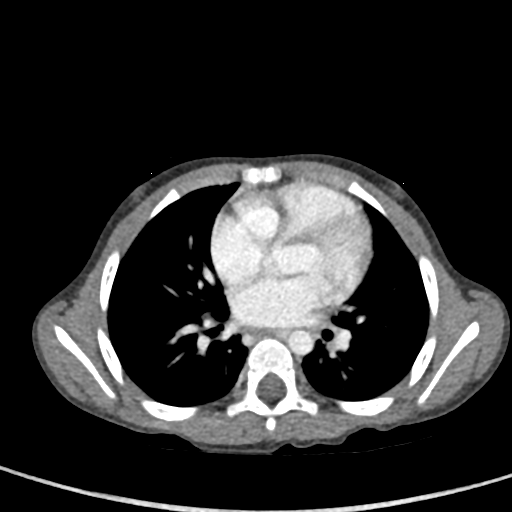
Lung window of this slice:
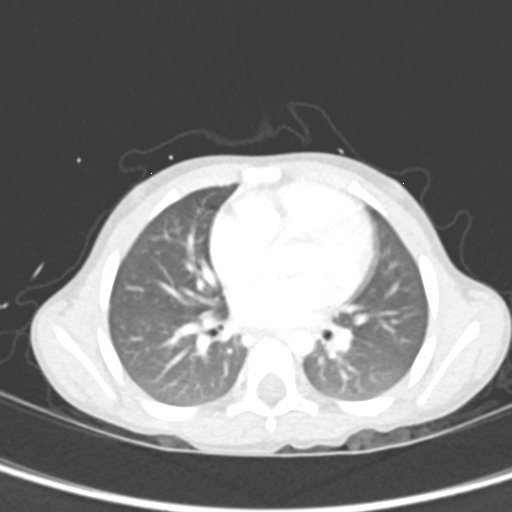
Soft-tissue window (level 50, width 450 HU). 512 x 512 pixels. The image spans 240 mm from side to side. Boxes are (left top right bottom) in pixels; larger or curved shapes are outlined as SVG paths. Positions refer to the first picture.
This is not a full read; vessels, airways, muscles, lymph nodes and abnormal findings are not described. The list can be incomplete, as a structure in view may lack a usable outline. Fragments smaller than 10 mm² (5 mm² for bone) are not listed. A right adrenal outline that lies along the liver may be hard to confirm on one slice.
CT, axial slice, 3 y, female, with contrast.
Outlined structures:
The spinal canal is at outline M270 374L275 375L285 386V395L274 402H269L261 399L257 393L261 381L267 375Z. The right lung is at outline M232 183L237 187L220 208L211 227L209 254L214 274L206 275L210 283L217 281L220 284L228 314L222 320L206 314L200 323L187 324L176 335L196 334L197 350L203 354L211 341L208 331L220 327L221 340L233 335L240 337L247 350L245 361L234 384L223 396L187 406L163 403L148 395L128 376L112 344L107 315L116 272L135 238L164 208L194 190Z; 43.8 cm². Left lung: outline M369 208L376 210L391 225L417 265L427 300V327L411 366L396 383L366 399H343L315 388L302 364L305 357L318 347L338 363L350 348L352 332L333 320L341 312L349 313L356 308L351 300L374 261V227L367 211Z; 25.9 cm². Heart at outline M299 181L332 188L362 210L371 240L369 263L355 289L339 304L340 308L318 325H243L231 315L212 259L214 224L223 207L232 199L248 192Z; 41.4 cm². The esophagus is at (239 328 274 339). The right nipple region is at (130 184 150 204). The left nipple region is at (389 183 404 201). Bones at outline M55 326L60 327L87 357L103 381L114 394L113 397H110L103 390L97 380L83 363L60 342L56 335Z; outline M99 329L108 339L117 357L121 370V383L114 377L102 355L97 337Z; outline M115 252L118 255V263L111 283L106 307L105 309H102L99 297L102 274L108 258Z; outline M144 401H152L167 406L180 408H194L195 410L192 415L185 419L165 420L152 415L144 407L142 403Z; outline M172 189L175 190L179 196L151 216V213L154 208Z; outline M268 339L276 340L289 351L296 391L303 400L316 405L314 414L302 409H289L283 413L271 415L258 414L249 409L232 415L228 414V409L241 402L246 396L248 388L247 374L250 369L248 359L252 350L259 342Z with a hole M268 371L276 373L285 382L287 388L286 396L273 410H270L255 394L258 381Z; (245 167 277 183); (266 418 275 430); outline M384 397L392 398L390 404L385 409L373 415H357L346 411L341 405L342 402H361Z; outline M353 182H355L373 197L381 206L384 213L366 200L349 191L348 188Z; outline M431 338L435 339V345L430 360L419 379L412 385H410L412 367L414 362L425 343Z; outline M473 322H476L478 325L477 335L456 354L447 365L427 397L420 403L418 401L420 396L428 387L444 360L466 328Z; outline M422 257L429 261L436 277L438 290V305L435 315H433L432 313L424 281L422 278V273L420 270V259Z. The skin surface is at outline M284 154H327L357 162L392 180L411 197L453 265L510 308V351L491 376L466 401L434 419L393 429L363 431L335 445L283 449L261 455L204 451L174 437L121 427L69 401L52 384L40 364L32 338L34 323L44 305L82 268L122 201L147 180L184 162L216 156L276 157Z.